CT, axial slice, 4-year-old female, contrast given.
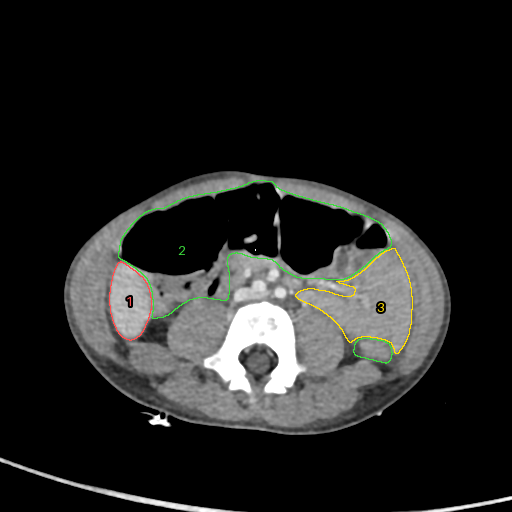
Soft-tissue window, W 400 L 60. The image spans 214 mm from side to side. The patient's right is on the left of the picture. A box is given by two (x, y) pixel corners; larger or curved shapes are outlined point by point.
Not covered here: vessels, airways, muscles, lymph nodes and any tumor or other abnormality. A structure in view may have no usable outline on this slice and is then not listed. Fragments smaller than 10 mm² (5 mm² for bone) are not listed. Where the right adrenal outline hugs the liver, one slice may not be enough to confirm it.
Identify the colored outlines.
1: liver
2: large intestine
3: small intestine
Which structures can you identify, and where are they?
The liver is at outline (120, 261) (143, 277) (151, 297) (151, 309) (145, 327) (139, 336) (131, 340) (122, 337) (118, 333) (110, 313) (110, 285) (114, 269). Large intestine: outline (256, 180) (272, 181) (287, 192) (368, 216) (383, 225) (391, 245) (344, 279) (296, 277) (271, 259) (232, 253) (227, 258) (229, 294) (226, 300) (198, 297) (188, 300) (168, 315) (152, 318) (152, 292) (147, 279) (118, 257) (120, 240) (126, 230) (148, 210) (163, 208) (188, 196) (234, 188); outline (361, 338) (383, 340) (389, 343) (392, 352) (390, 360) (385, 363) (355, 355) (353, 352) (354, 344) (358, 339). Small intestine at outline (391, 248) (395, 248) (405, 267) (412, 296) (409, 334) (398, 353) (394, 352) (390, 342) (376, 337) (362, 336) (349, 342) (329, 316) (295, 296) (298, 291) (307, 288) (350, 296) (355, 289) (336, 281) (353, 277). Skeleton: outline (262, 302) (280, 307) (289, 316) (293, 326) (296, 363) (303, 368) (283, 393) (264, 390) (278, 364) (278, 355) (265, 343) (252, 343) (238, 354) (238, 361) (245, 370) (244, 375) (249, 383) (249, 392) (230, 389) (228, 380) (213, 368) (204, 365) (204, 360) (216, 354) (222, 347) (237, 311) (249, 304). Outer skin contour: outline (217, 171) (302, 179) (331, 186) (395, 217) (430, 249) (449, 289) (447, 331) (426, 372) (390, 406) (357, 424) (317, 435) (282, 435) (198, 425) (143, 407) (109, 383) (82, 352) (70, 329) (64, 303) (67, 273) (79, 249) (108, 221) (161, 190) (193, 176).